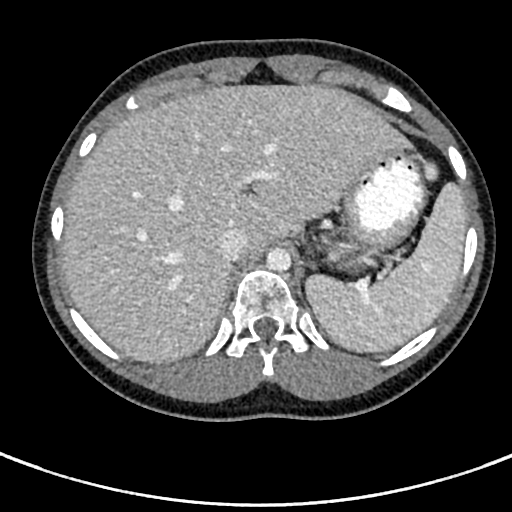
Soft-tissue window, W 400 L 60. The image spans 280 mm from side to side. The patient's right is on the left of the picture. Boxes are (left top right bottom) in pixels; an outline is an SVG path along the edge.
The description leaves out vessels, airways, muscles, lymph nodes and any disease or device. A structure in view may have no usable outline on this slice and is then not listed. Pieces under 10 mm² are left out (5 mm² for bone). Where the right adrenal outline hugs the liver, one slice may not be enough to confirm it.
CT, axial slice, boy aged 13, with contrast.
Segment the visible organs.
Liver: outline M235 85L309 86L338 91L375 112L416 148H397L379 154L363 168L326 213L240 259L231 269L211 336L197 354L163 365L136 361L108 345L80 314L70 297L62 268L63 224L70 189L93 147L119 122L182 96Z. Spinal canal at (253 317 278 337). Spleen: outline M450 181L458 186L463 199L465 231L459 270L443 309L418 335L384 352L359 353L335 344L311 308L306 287L309 275L322 274L356 285L385 278L415 250L438 194Z. The pancreas is at (322 244 355 261). Stomach: outline M390 153L411 157L424 176L426 196L419 217L409 234L392 247L367 250L352 246L339 235L342 201L362 173L374 161Z. Large intestine at (422 157 439 183). The bones are at (52 208 63 238); outline M72 311H75L80 315L98 337L115 353V357L107 355L86 338L75 324L71 315Z; (80 134 95 155); (127 99 135 108); outline M257 270L274 274L286 285L297 307L296 319L299 321L308 314L325 342V348L319 347L297 324L296 328L306 348L296 351L288 341L276 338L278 322L272 317H265L253 323L258 339L249 342L239 356L228 353L236 334L233 329L221 347L208 354L222 321L226 319L232 325L234 323L233 310L241 282L246 275Z; (262 351 273 375); outline M392 88L398 91L409 104L410 108L407 111L393 107L384 101L388 91Z; outline M431 329L434 330L433 335L427 343L417 351L395 363L384 364V362L387 359L390 358L409 342Z; (449 148 465 177); (464 229 476 271). Skin surface at outline M228 38H319L364 50L390 62L410 76L451 121L473 153L487 185L495 220V258L487 291L473 322L434 371L400 397L366 413L316 421L274 416L242 421H197L147 409L97 381L64 346L40 302L32 269V232L36 211L50 168L76 123L98 95L139 60L181 44Z.